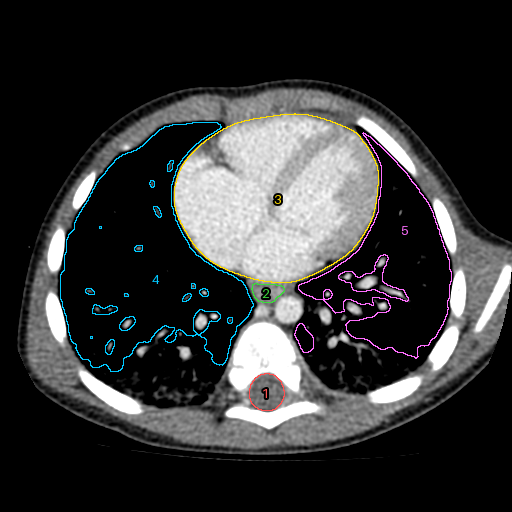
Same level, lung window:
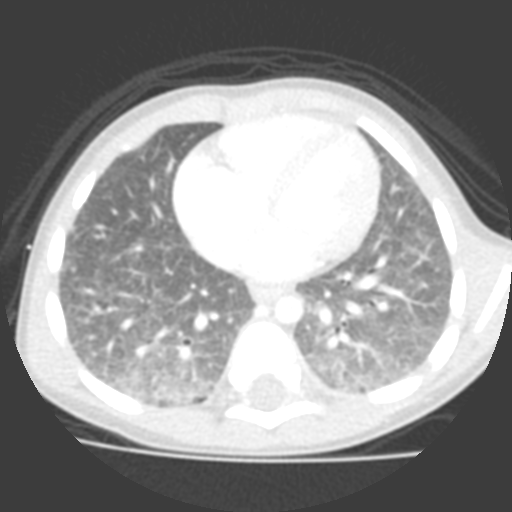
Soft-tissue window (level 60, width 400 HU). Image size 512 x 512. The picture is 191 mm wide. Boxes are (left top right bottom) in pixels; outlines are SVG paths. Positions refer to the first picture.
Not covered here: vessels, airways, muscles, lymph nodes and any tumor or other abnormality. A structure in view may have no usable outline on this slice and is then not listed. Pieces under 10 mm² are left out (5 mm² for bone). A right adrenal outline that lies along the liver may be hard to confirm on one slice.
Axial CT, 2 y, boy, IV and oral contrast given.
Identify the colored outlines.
1: spinal canal
2: esophagus
3: heart
4: right lung
5: left lung
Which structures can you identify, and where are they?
- Right lung: outline M192 122H217L221 127L197 143L177 166L171 185L173 213L195 253L217 269L241 280L253 306L236 327L222 365L212 361V355L204 348L206 340L197 334L186 335L179 329L173 341H165L174 329L165 325L150 341L139 342L123 359L120 370L110 371L105 364L92 367L87 359L80 357L70 339L60 299V274L64 269L68 234L96 182L116 158L135 150L164 126Z with a hole M200 309L216 311L220 317L216 321L211 320L198 334L193 329V318Z
- Heart: outline M294 113L330 120L360 136L377 165L375 208L357 244L333 264L291 282L253 279L220 267L195 247L178 219L174 186L187 157L218 131L244 120Z
- Spinal canal: (249 373 284 410)
- Esophagus: (251 283 284 302)
- Left lung: (294 323 313 352); outline M363 132L397 162L426 199L449 259L451 281L447 314L429 344L417 348L416 358L391 347L380 349L366 339L351 336L346 330L345 324L349 320L387 311L390 306L386 299L373 297V305L346 299L344 311L335 313L322 299H315L298 289L299 284L329 271L354 253L374 221L378 211L381 166Z with a hole M384 254L388 258L382 281L402 289L408 298L406 301L375 289L354 290L350 282L338 277L345 271H351L357 277L371 273L378 258Z
- Bones: (46 293 65 342); (47 228 64 271); (73 172 95 208); outline M81 370L88 373L117 392L134 400L139 405L141 411L139 413H126L109 405L97 396L83 382L79 374Z; outline M304 401L315 404L319 407V409L317 411L303 413L291 417L271 428H267L257 423L237 417H229L226 414L229 409L235 406H244L254 410L271 412L293 403Z; outline M259 322L275 325L290 341L295 353V360L292 363L299 367L300 377L297 391L290 389L269 371L258 374L242 390L237 389L231 382L229 373L234 366L233 354L237 344L247 328Z; outline M363 117L379 126L401 147L411 160L415 168L414 174L409 171L369 131L358 123V120Z; outline M413 377H419L420 383L410 394L405 397L395 401L381 403L374 402L371 400L370 394L372 392L407 378Z; (429 326 458 370); (434 199 456 252); (450 270 465 316); outline M506 265L510 267V271L508 273V284L483 327L479 331H476V324L494 290V287L498 281L503 268Z
- Skin surface: outline M278 79L333 82L379 101L424 142L474 214L495 232L510 237L511 282L507 300L510 310L484 366L458 392L423 415L361 443L318 453L244 456L164 449L128 439L55 403L37 386L24 363L18 341V319L34 242L48 208L73 167L112 124L155 98L193 87L241 85Z